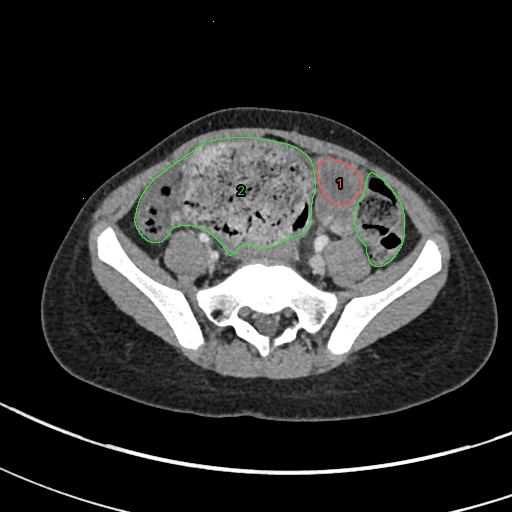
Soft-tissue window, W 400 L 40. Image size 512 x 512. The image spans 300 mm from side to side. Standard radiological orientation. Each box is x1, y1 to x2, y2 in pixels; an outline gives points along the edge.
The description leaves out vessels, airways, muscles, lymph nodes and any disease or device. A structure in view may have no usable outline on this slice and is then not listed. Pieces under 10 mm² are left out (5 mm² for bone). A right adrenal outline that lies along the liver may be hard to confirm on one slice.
Axial CT image, female, 10 years old, with contrast.
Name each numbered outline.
1: urinary bladder
2: large intestine
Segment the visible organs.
Large intestine: outline [230, 137, 254, 137, 286, 143, 309, 157, 313, 165, 315, 192, 307, 230, 271, 247, 243, 244, 231, 255, 207, 231, 191, 225, 172, 228, 159, 242, 142, 237, 134, 217, 138, 201, 149, 183, 199, 145]; outline [370, 172, 381, 177, 390, 186, 398, 197, 404, 213, 404, 236, 401, 247, 389, 262, 381, 266, 374, 266, 369, 262, 366, 247, 357, 236, 354, 223, 356, 206, 364, 193, 366, 179]
Urinary bladder: x1=317 y1=159 x2=361 y2=204
Skeleton: outline [108, 228, 112, 229, 127, 257, 141, 272, 155, 282, 182, 293, 199, 327, 203, 341, 195, 349, 184, 347, 157, 306, 121, 272, 100, 259, 97, 240]; outline [258, 263, 267, 267, 278, 265, 289, 268, 316, 289, 332, 294, 336, 299, 335, 308, 318, 329, 310, 332, 299, 327, 293, 339, 277, 345, 276, 339, 299, 323, 296, 311, 288, 305, 273, 312, 241, 306, 237, 317, 268, 339, 266, 355, 238, 335, 232, 325, 219, 325, 211, 320, 197, 298, 198, 292, 222, 283, 244, 266]; outline [428, 240, 436, 245, 440, 254, 441, 266, 439, 270, 384, 306, 363, 327, 347, 351, 339, 354, 333, 353, 328, 348, 328, 342, 345, 307, 354, 298, 376, 294, 403, 277, 415, 263]
Outer skin contour: outline [245, 106, 308, 112, 340, 122, 389, 153, 447, 206, 487, 276, 497, 311, 493, 349, 483, 366, 468, 381, 426, 403, 388, 415, 346, 421, 274, 421, 157, 411, 89, 385, 69, 374, 57, 362, 42, 330, 42, 289, 52, 260, 82, 206, 110, 177, 185, 124, 217, 110]